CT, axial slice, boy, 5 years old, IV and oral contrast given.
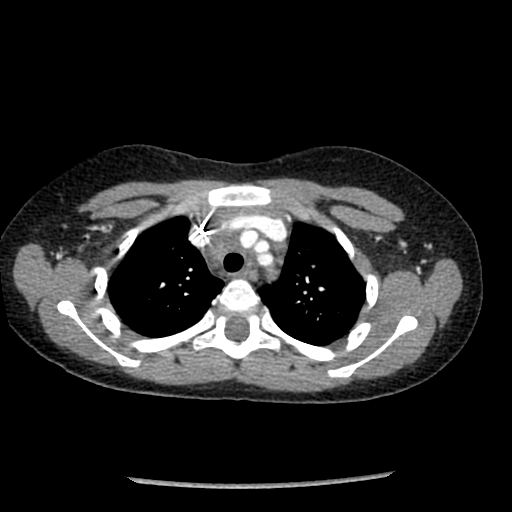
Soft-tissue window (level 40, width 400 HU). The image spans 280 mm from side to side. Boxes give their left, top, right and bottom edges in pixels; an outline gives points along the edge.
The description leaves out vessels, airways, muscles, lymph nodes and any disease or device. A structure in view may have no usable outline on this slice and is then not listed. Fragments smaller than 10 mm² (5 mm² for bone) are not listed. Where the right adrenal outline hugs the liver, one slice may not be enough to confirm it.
Outlined structures:
[{"structure": "right lung", "location": ["outline (178, 217) (188, 223) (187, 241) (199, 252) (210, 274) (223, 284) (195, 322) (168, 335) (144, 335) (133, 329) (114, 307) (110, 298) (110, 280) (134, 243) (146, 231)"], "area": "area 26.0 cm²"},
{"structure": "vertebral canal", "location": ["left=225, top=317, right=249, bottom=341"]},
{"structure": "esophagus", "location": ["left=240, top=269, right=257, bottom=281"]},
{"structure": "left lung", "location": ["outline (297, 224) (330, 234) (363, 282) (363, 301) (355, 320) (344, 333) (328, 343) (309, 343) (287, 333) (275, 321) (260, 294) (264, 287) (273, 286) (280, 279) (292, 231)"], "area": "area 23.6 cm²"},
{"structure": "bone", "location": ["outline (64, 300) (67, 300) (72, 303) (81, 322) (103, 344) (116, 353) (125, 356) (131, 360) (138, 360) (139, 364) (137, 366) (122, 365) (109, 351) (104, 349) (94, 341) (72, 317) (60, 312) (57, 308) (57, 305)", "left=94, top=268, right=107, bottom=298", "outline (101, 308) (108, 309) (117, 318) (119, 322) (119, 333) (116, 337) (114, 336) (113, 332) (108, 329) (104, 324) (102, 315) (100, 313) (97, 313) (97, 311)", "left=119, top=229, right=140, bottom=255", "outline (208, 311) (211, 312) (213, 316) (213, 323) (209, 327) (202, 331) (195, 332) (184, 339) (179, 339) (165, 349) (153, 352) (143, 352) (133, 345) (134, 343) (141, 340) (167, 338) (174, 334) (178, 334) (184, 330) (188, 330) (198, 324)", "outline (253, 315) (259, 319) (259, 329) (279, 341) (279, 346) (277, 348) (260, 347) (251, 350) (243, 357) (233, 357) (218, 347) (207, 346) (201, 349) (196, 349) (194, 347) (194, 340) (214, 329) (216, 327) (216, 320) (220, 317) (222, 317) (225, 321) (225, 337) (234, 342) (236, 345) (239, 345) (245, 341) (250, 334) (249, 318)", "left=209, top=185, right=269, bottom=206", "left=218, top=280, right=258, bottom=310", "outline (266, 311) (272, 321) (285, 334) (305, 344) (327, 349) (333, 355) (331, 358) (328, 360) (316, 360) (310, 358) (301, 352) (296, 346) (286, 341) (281, 336) (265, 329) (262, 325) (262, 318)", "outline (406, 315) (412, 316) (416, 319) (417, 325) (413, 329) (400, 334) (379, 353) (359, 365) (348, 376) (331, 376) (328, 373) (328, 371) (330, 370) (336, 370) (345, 366) (355, 364) (371, 355) (394, 334) (400, 320)", "left=333, top=228, right=354, bottom=256", "outline (362, 323) (368, 324) (369, 330) (360, 344) (353, 349) (349, 350) (347, 346) (349, 343) (350, 333)", "left=366, top=275, right=378, bottom=305"]},
{"structure": "body surface (skin)", "location": ["outline (131, 144) (159, 146) (236, 162) (263, 160) (312, 147) (349, 146) (398, 162) (440, 192) (463, 217) (475, 237) (481, 263) (482, 299) (470, 336) (453, 359) (425, 381) (391, 395) (346, 403) (297, 404) (164, 397) (107, 388) (69, 373) (29, 347) (10, 323) (1, 299) (1, 230) (37, 190) (69, 167) (103, 150)"]}]